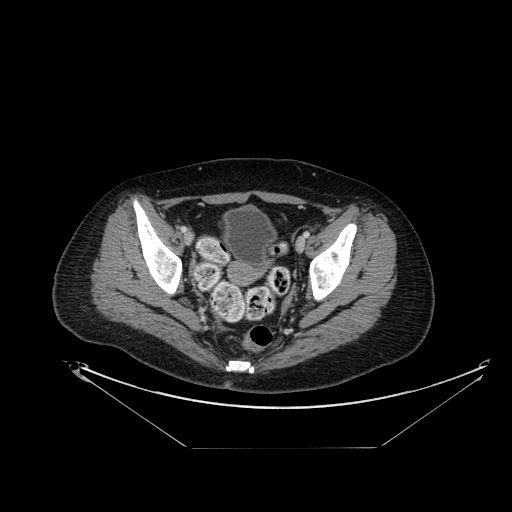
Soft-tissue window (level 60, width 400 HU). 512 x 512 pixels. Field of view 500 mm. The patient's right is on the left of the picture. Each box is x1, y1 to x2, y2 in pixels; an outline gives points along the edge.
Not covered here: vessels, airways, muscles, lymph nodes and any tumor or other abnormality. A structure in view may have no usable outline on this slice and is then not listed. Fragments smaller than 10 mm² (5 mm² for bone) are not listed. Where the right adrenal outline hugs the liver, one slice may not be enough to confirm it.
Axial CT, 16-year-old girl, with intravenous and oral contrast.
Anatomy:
| Label | Position |
|---|---|
| Large intestine | outline [203, 235, 214, 236, 227, 247, 230, 258, 221, 269, 220, 278, 235, 285, 243, 293, 249, 288, 262, 286, 272, 267, 281, 265, 288, 269, 289, 288, 284, 294, 275, 297, 275, 308, 272, 313, 258, 320, 252, 321, 242, 317, 236, 322, 229, 322, 214, 311, 209, 300, 210, 292, 201, 291, 193, 277, 193, 269, 202, 259, 194, 242]; outline [280, 241, 284, 241, 287, 243, 287, 252, 281, 257, 271, 256, 268, 252, 268, 248, 272, 244] |
| Urinary bladder | outline [247, 204, 253, 205, 264, 213, 277, 233, 277, 238, 266, 248, 264, 263, 258, 266, 248, 265, 239, 261, 222, 236, 225, 227, 222, 214] |
| Rectum | outline [256, 324, 263, 324, 268, 327, 272, 332, 274, 339, 271, 344, 258, 352, 245, 351, 239, 347, 240, 341, 245, 333] |
| Uterus and cervix | outline [232, 261, 237, 261, 255, 268, 259, 274, 258, 278, 246, 286, 239, 286, 235, 284, 228, 278, 227, 275, 227, 266] |
| Skeleton | outline [134, 202, 139, 204, 162, 243, 181, 261, 182, 269, 180, 279, 176, 290, 172, 294, 162, 289, 149, 272, 138, 235]; outline [231, 361, 248, 362, 249, 365, 253, 368, 253, 371, 250, 372, 248, 368, 244, 370, 238, 368, 227, 370, 226, 367, 229, 365]; outline [348, 224, 353, 224, 356, 227, 355, 235, 350, 247, 348, 265, 340, 282, 326, 296, 318, 300, 313, 296, 311, 288, 309, 275, 310, 264, 316, 256, 326, 250, 337, 239, 340, 232] |
| Outer skin contour | outline [220, 158, 300, 160, 364, 182, 389, 198, 416, 231, 433, 277, 433, 316, 420, 345, 394, 363, 337, 385, 279, 395, 252, 395, 183, 381, 145, 365, 115, 347, 89, 343, 71, 333, 54, 312, 52, 285, 56, 266, 66, 245, 91, 208, 109, 190, 136, 176] |